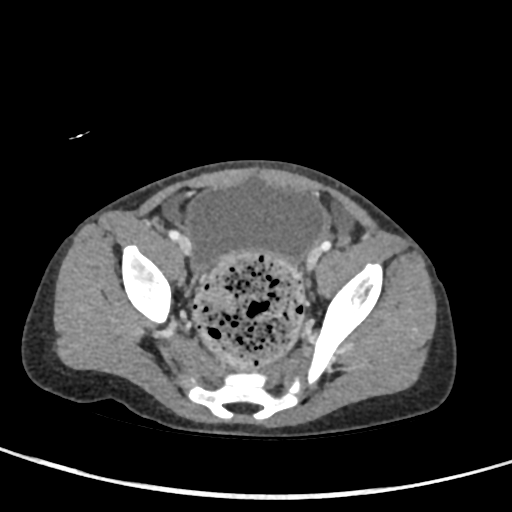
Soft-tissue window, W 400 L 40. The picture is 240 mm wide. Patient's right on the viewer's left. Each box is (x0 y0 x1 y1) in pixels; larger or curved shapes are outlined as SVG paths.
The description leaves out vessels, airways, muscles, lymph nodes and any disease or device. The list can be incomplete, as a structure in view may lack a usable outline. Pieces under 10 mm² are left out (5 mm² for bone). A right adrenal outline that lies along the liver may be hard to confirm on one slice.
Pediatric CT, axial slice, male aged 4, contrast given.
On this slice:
Urinary bladder at outline M250 174L313 196L325 213V232L297 263L273 253L243 251L203 269H196L191 261L187 219L191 202L204 190L237 182Z; about 21.0 cm² on this slice. The rectum is at outline M245 253L267 254L287 262L301 281L305 306L299 333L285 354L267 365L240 370L222 362L202 342L193 322L192 304L211 268Z; about 22.8 cm² on this slice. Small intestine at (330 202 353 233); about 1.1 cm² on this slice. The skeleton is at outline M130 245H134L161 272L169 285V310L162 322H156L147 317L134 306L128 297L123 281L122 260L124 249Z; outline M238 374H258L262 376L264 381L261 388L275 400H280L288 394L290 388L297 381L299 387L293 394L296 398L295 404L278 410L268 417L258 419L254 415L264 408L260 403L248 400L230 401L221 405L232 415L229 418H222L214 414L202 403L192 400L189 396L190 391L196 386L209 392H215L226 384V379L229 376Z; outline M368 264H378L381 268V287L376 302L369 313L339 343L327 365L311 383L308 380V375L315 343L327 309L338 292Z. Outer skin contour at outline M232 160L283 161L322 172L364 196L420 245L447 294L455 333V376L448 395L439 406L412 421L359 433L291 440L231 439L172 431L110 402H67L46 392L30 378L22 360L26 317L47 264L70 232L96 210L138 188L177 172Z.